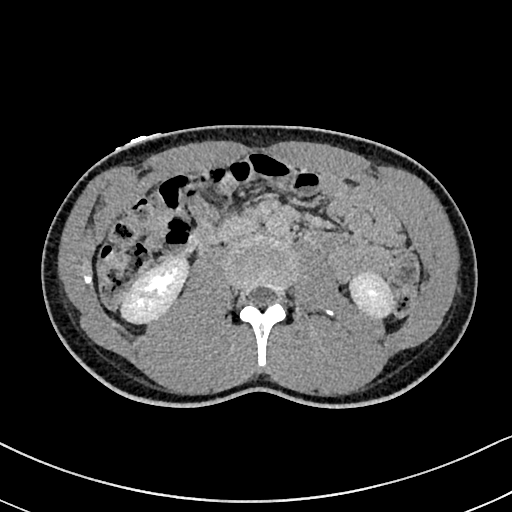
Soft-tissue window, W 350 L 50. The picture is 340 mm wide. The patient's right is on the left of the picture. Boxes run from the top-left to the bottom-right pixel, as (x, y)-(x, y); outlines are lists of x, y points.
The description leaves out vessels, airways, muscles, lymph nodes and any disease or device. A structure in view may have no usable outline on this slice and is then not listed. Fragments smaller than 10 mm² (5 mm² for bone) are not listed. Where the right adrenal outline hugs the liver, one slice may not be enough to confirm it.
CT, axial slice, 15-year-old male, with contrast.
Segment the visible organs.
Large intestine: outline (135, 241) (141, 241) (149, 248) (153, 255) (153, 264) (132, 282) (117, 309) (112, 311) (101, 301) (98, 292) (98, 253) (101, 246) (106, 243) (122, 245); (393, 285)-(416, 318)
Small intestine: outline (258, 150) (294, 168) (326, 173) (383, 202) (400, 221) (405, 244) (417, 256) (417, 281) (393, 287) (381, 274) (362, 270) (340, 283) (326, 255) (304, 237) (306, 230) (342, 230) (326, 214) (326, 197) (323, 194) (310, 197) (294, 195) (265, 179) (248, 181) (230, 195) (218, 195) (217, 240) (213, 244) (200, 245) (188, 256) (176, 255) (157, 263) (153, 251) (142, 239) (124, 243) (108, 240) (109, 231) (121, 215) (168, 176) (208, 170)
Right kidney: outline (177, 258) (187, 259) (189, 269) (183, 285) (168, 308) (157, 318) (146, 323) (135, 324) (125, 320) (121, 314) (121, 307) (136, 280) (147, 271)
Spinal canal: (252, 287)-(275, 306)
Left kidney: (349, 272)-(392, 317)
Bones: (85, 276)-(91, 282); outline (276, 303) (278, 303) (282, 307) (285, 316) (283, 319) (277, 321) (270, 328) (266, 341) (266, 362) (263, 365) (260, 365) (258, 363) (257, 342) (252, 325) (248, 321) (244, 321) (240, 317) (240, 312) (246, 306) (250, 305) (257, 309) (261, 314) (263, 314) (270, 306)
Skin surface: outline (218, 124) (307, 126) (358, 136) (407, 155) (444, 187) (459, 209) (471, 236) (477, 264) (477, 291) (471, 317) (459, 341) (419, 383) (396, 397) (359, 407) (316, 407) (261, 391) (199, 407) (167, 407) (136, 401) (115, 392) (90, 374) (68, 351) (48, 315) (41, 279) (46, 236) (65, 197) (95, 163) (133, 139)